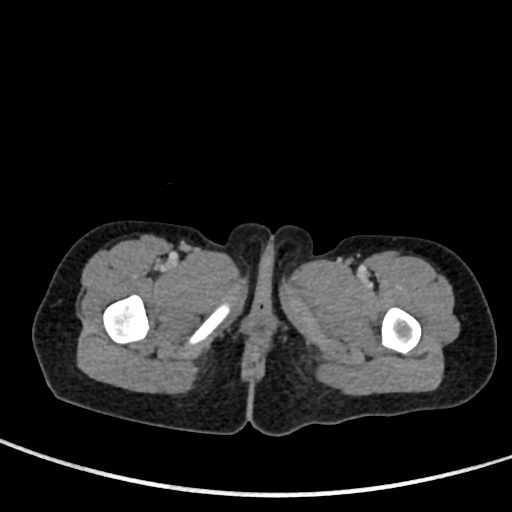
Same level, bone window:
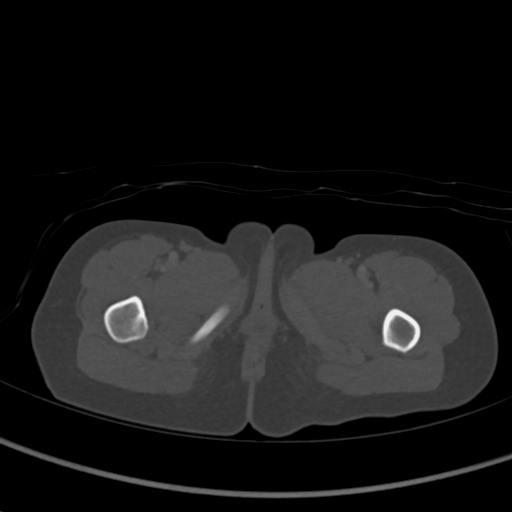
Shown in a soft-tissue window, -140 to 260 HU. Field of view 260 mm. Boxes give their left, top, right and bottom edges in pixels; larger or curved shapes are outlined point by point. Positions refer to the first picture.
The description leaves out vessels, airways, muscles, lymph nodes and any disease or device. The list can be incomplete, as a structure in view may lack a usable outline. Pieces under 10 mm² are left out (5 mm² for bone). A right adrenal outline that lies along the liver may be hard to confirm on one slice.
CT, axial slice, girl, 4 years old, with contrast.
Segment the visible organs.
| Structure | Location |
|---|---|
| Right proximal femur | left=103, top=295, right=147, bottom=343 |
| Other bones | outline (223, 305) (228, 308) (228, 311) (221, 321) (204, 338) (192, 343) (190, 339) (193, 335) (205, 321) (218, 308); left=382, top=307, right=420, bottom=353 |
| Skin surface | outline (122, 220) (178, 224) (213, 238) (223, 237) (248, 223) (294, 226) (305, 231) (323, 248) (352, 236) (367, 234) (411, 236) (441, 244) (468, 266) (486, 298) (497, 343) (493, 371) (482, 389) (457, 407) (367, 417) (313, 426) (280, 436) (253, 430) (228, 435) (175, 431) (117, 419) (66, 403) (49, 389) (38, 365) (32, 342) (34, 317) (58, 264) (71, 246) (90, 230) |